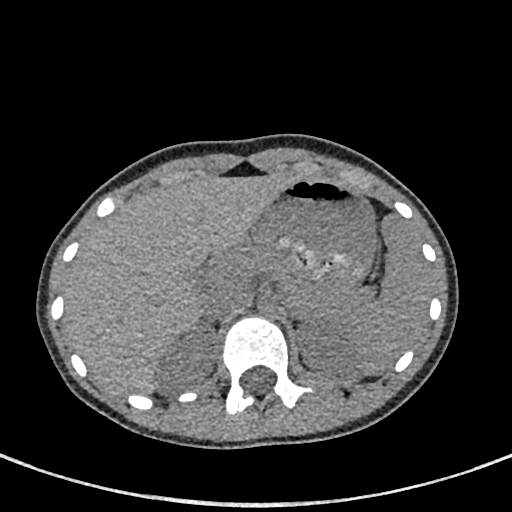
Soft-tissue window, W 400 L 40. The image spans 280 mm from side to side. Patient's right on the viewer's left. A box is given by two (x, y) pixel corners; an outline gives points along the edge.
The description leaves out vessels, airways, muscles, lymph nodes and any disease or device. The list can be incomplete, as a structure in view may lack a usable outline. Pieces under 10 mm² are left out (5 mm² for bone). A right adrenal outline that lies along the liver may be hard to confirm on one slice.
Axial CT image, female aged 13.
Anatomy:
Liver: outline (289, 171) (297, 171) (298, 174) (242, 229) (200, 260) (195, 276) (198, 317) (158, 354) (153, 368) (154, 390) (148, 394) (128, 395) (106, 386) (73, 344) (65, 316) (74, 264) (92, 235) (126, 203) (163, 186) (207, 178) (250, 179)
Right kidney: outline (200, 321) (207, 321) (212, 324) (217, 333) (213, 370) (205, 379) (165, 397) (159, 392) (156, 384) (158, 361) (175, 340)
Duodenum: (197, 252)-(217, 319)
Pancreas: outline (245, 244) (260, 246) (280, 261) (315, 277) (370, 293) (376, 299) (370, 317) (365, 323) (348, 328) (295, 315) (280, 288) (268, 274) (246, 270) (236, 261) (233, 250)
Spinal canal: (240, 365)-(276, 395)
Stomach: outline (304, 174) (320, 175) (344, 184) (361, 195) (373, 212) (375, 252) (368, 270) (357, 284) (338, 283) (293, 265) (244, 234) (268, 204)
Left kidney: outline (304, 321) (339, 328) (359, 340) (361, 362) (354, 375) (347, 378) (329, 377) (316, 373) (305, 365) (299, 346) (299, 327)
Spleen: outline (393, 212) (410, 222) (427, 262) (431, 293) (426, 324) (418, 340) (389, 370) (366, 374) (363, 372) (363, 343) (357, 332) (370, 321) (380, 298) (387, 262) (383, 222)
Bones: (51, 297)-(63, 318); (63, 243)-(78, 261); (71, 355)-(86, 375); (97, 198)-(113, 216); (129, 395)-(151, 409); (180, 393)-(196, 401); outline (247, 318) (259, 318) (277, 327) (286, 346) (288, 379) (298, 387) (311, 390) (299, 395) (291, 407) (288, 407) (275, 392) (277, 374) (268, 366) (259, 363) (244, 370) (238, 378) (238, 385) (242, 390) (241, 396) (244, 399) (250, 397) (253, 401) (233, 414) (226, 409) (226, 400) (232, 386) (231, 374) (223, 356) (226, 337) (233, 326); (395, 202)-(411, 217); (396, 352)-(412, 371); (422, 244)-(435, 260); (429, 299)-(440, 319)
Skin surface: outline (272, 134) (305, 134) (351, 148) (386, 169) (429, 210) (447, 239) (457, 273) (457, 314) (447, 347) (430, 376) (401, 406) (378, 422) (341, 437) (242, 449) (202, 449) (175, 445) (130, 431) (80, 400) (66, 385) (48, 353) (36, 314) (38, 282) (48, 249) (70, 217) (99, 186) (140, 158) (185, 142) (236, 140)